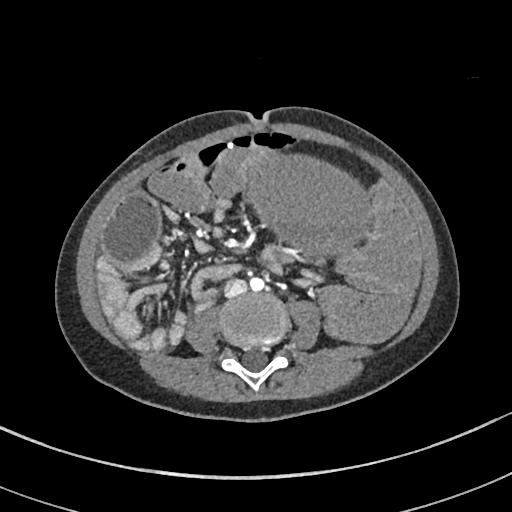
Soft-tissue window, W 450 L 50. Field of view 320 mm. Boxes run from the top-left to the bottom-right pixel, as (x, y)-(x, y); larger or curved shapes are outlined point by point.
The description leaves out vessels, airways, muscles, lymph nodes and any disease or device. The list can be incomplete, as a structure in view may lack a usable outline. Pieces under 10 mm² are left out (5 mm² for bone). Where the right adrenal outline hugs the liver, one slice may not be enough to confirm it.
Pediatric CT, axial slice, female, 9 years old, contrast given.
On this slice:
Small intestine: outline (133, 190) (145, 193) (157, 205) (162, 220) (157, 241) (163, 251) (153, 267) (137, 271) (129, 278) (126, 289) (131, 293) (151, 284) (168, 284) (160, 295) (142, 299) (136, 306) (136, 316) (140, 326) (147, 330) (169, 327) (176, 307) (184, 312) (186, 326) (183, 336) (179, 344) (169, 351) (144, 353) (130, 348) (111, 333) (100, 311) (96, 258) (102, 227) (113, 207); (162, 205)-(180, 224); outline (192, 216) (198, 217) (210, 226) (222, 228) (223, 234) (221, 236) (214, 236) (209, 231) (191, 223) (189, 220); outline (224, 264) (243, 264) (245, 267) (237, 275) (225, 280) (220, 281) (206, 279) (203, 282) (202, 287) (204, 289) (217, 289) (219, 293) (219, 299) (211, 307) (194, 314) (196, 303) (190, 291) (193, 277) (202, 268); (191, 236)-(214, 254); (214, 199)-(231, 223); (258, 244)-(294, 274); (292, 268)-(325, 288). Large intestine: outline (259, 131) (287, 132) (297, 136) (299, 141) (251, 159) (246, 167) (243, 188) (235, 194) (219, 198) (211, 211) (185, 211) (148, 191) (148, 177) (172, 160) (223, 140); outline (380, 177) (399, 194) (414, 220) (421, 248) (419, 282) (410, 314) (395, 335) (378, 344) (342, 341) (325, 330) (316, 292) (321, 287) (344, 282) (344, 277) (335, 270) (335, 262) (353, 253) (368, 236) (374, 215) (370, 188). The stomach is at outline (272, 154) (303, 154) (319, 158) (341, 169) (363, 186) (370, 199) (371, 220) (365, 237) (354, 249) (332, 257) (312, 256) (284, 242) (268, 226) (250, 201) (247, 184) (249, 165) (262, 156). Bones: outline (278, 356) (284, 357) (287, 360) (287, 365) (284, 367) (278, 367) (271, 372) (256, 390) (238, 374) (233, 371) (228, 371) (224, 369) (222, 366) (222, 362) (225, 359) (232, 358) (243, 368) (250, 372) (257, 373) (263, 370). The skin surface is at outline (287, 106) (323, 110) (363, 128) (391, 148) (427, 187) (449, 230) (459, 276) (457, 314) (447, 336) (417, 366) (366, 397) (325, 411) (268, 423) (220, 421) (173, 413) (136, 401) (97, 380) (68, 345) (58, 322) (54, 300) (60, 250) (82, 206) (132, 153) (182, 120) (218, 110) (261, 114).